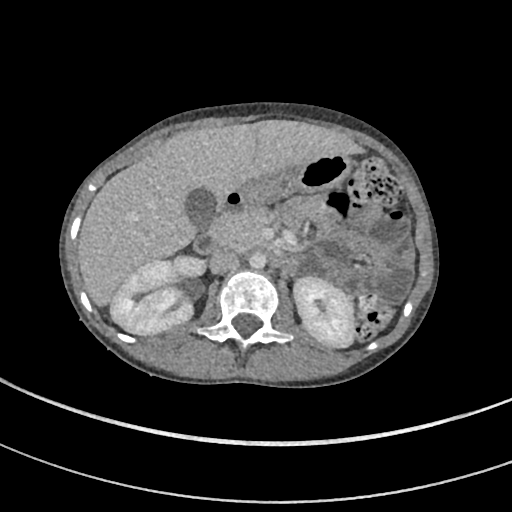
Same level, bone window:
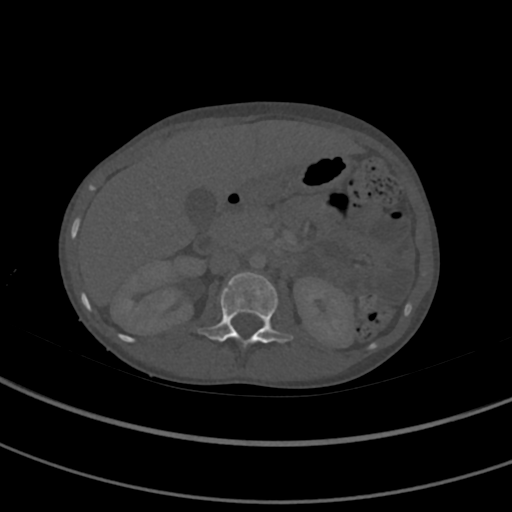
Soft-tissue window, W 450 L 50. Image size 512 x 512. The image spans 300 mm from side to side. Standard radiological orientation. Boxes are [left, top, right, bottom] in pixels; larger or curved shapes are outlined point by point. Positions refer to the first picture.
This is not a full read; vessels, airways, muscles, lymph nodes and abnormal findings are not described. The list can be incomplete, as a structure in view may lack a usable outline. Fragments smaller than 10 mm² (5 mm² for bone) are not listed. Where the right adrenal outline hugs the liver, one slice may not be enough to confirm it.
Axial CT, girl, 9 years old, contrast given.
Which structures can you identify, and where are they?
[{"structure": "spinal canal", "location": ["[233, 314, 259, 335]"]},
{"structure": "liver", "location": ["outline 262,120 290,120 326,127 344,134 363,149 319,155 252,177 230,188 222,199 206,185 192,185 179,201 179,207 193,231 188,244 177,254 140,263 120,282 109,300 98,305 84,286 79,239 86,212 103,186 174,134"]},
{"structure": "gallbladder", "location": ["[182, 187, 218, 230]"]},
{"structure": "stomach", "location": ["outline 336,154 348,156 350,167 345,177 334,185 312,193 292,193 258,207 250,207 245,203 240,188 242,184 315,158"]},
{"structure": "pancreas", "location": ["[210, 208, 272, 252]"]},
{"structure": "duodenum", "location": ["[192, 232, 217, 255]", "[221, 188, 243, 212]"]},
{"structure": "small intestine", "location": ["outline 340,185 353,202 398,208 410,220 410,235 416,249 414,280 406,297 398,304 385,300 372,290 349,294 331,280 314,273 292,276 282,267 282,254 308,249 316,232 308,219 296,230 288,226 281,217 283,202 293,196 313,196"]},
{"structure": "large intestine", "location": ["[346, 154, 403, 206]", "[356, 293, 395, 342]"]},
{"structure": "right kidney", "location": ["outline 184,256 199,258 205,264 205,270 200,276 181,275 176,280 177,285 193,303 191,317 176,327 154,335 135,334 121,328 113,320 110,307 116,292 126,279 148,262"]},
{"structure": "left kidney", "location": ["outline 305,276 321,278 331,283 350,301 353,314 353,340 349,345 339,348 329,347 315,339 302,326 295,301 294,284"]},
{"structure": "bones", "location": ["[71, 218, 79, 238]", "[81, 293, 91, 310]", "[118, 334, 134, 342]", "outline 241,272 259,274 273,286 277,295 277,305 269,321 271,327 278,332 279,338 291,336 290,339 283,342 274,340 267,343 256,341 245,346 240,339 234,337 219,341 198,331 202,332 221,321 220,295 222,290 233,276 with a hole 241,311 254,313 264,322 263,326 246,340 241,339 230,322", "[370, 342, 377, 347]", "[405, 304, 411, 315]"]},
{"structure": "skin surface", "location": ["outline 245,102 310,104 353,116 380,131 398,147 423,188 435,225 439,252 433,297 422,321 406,342 374,368 347,381 321,387 285,389 251,383 194,385 156,377 130,365 105,347 82,322 66,291 59,261 60,231 68,205 84,179 111,154 165,118 197,108"]}]